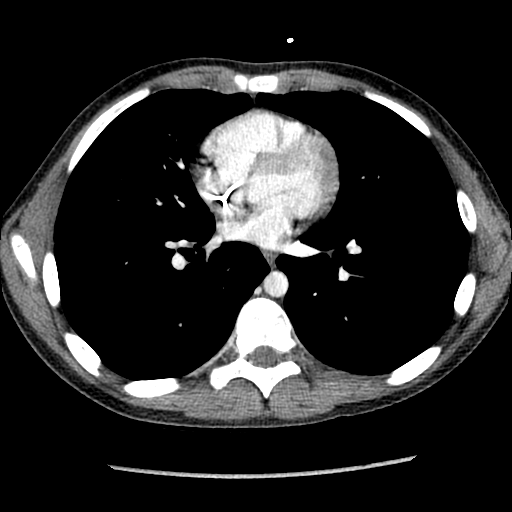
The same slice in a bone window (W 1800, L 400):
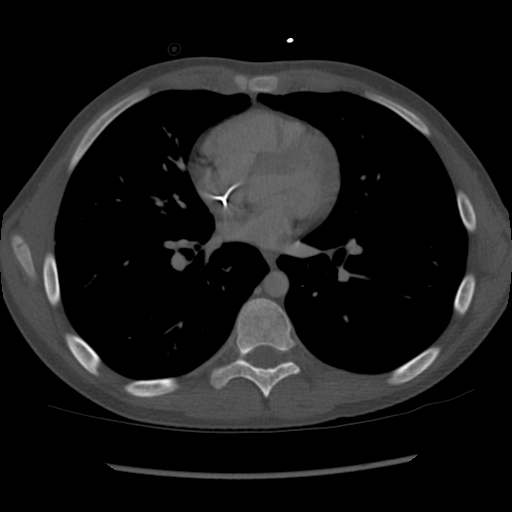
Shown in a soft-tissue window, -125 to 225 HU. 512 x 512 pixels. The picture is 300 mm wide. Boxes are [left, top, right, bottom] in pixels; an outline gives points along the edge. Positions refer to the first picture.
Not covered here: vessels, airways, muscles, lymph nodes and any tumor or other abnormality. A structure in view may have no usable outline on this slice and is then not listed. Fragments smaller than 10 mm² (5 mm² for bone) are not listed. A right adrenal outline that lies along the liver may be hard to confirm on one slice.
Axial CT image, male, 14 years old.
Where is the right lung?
Outline 164,90 209,90 227,96 247,95 247,108 205,130 193,144 186,161 181,157 168,158 179,169 188,172 195,191 213,217 215,227 200,248 203,260 206,263 225,242 243,242 259,251 269,270 239,308 227,338 209,358 175,377 132,379 109,367 66,316 54,253 54,230 70,176 94,141 124,111 with a hole 174,193 185,203 184,208 173,198 with a hole 154,195 164,202 162,206 154,203 with a hole 182,238 197,243 193,249 181,250 190,263 178,271 169,262 173,252 163,243 167,239.
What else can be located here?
- Heart: outline 254,109 278,112 311,126 329,142 337,161 337,191 327,210 278,249 226,234 194,183 196,158 206,137 229,118
- Spinal canal: [251, 346, 277, 369]
- Left lung: outline 293,92 349,92 384,106 427,139 441,160 455,193 459,218 467,233 467,257 465,272 453,296 451,317 430,345 383,373 356,373 319,359 298,336 284,306 290,280 276,261 282,254 295,258 325,254 332,258 336,247 319,249 305,243 303,238 328,217 340,191 340,162 327,136 307,121 273,109 257,99 260,94 283,96 with a hole 351,237 363,251 346,257 342,246 with a hole 342,263 349,271 365,275 368,279 351,278 339,282 337,266
- Esophagus: [264, 251, 276, 264]
- Bones: outline 15,235 20,236 29,248 35,272 33,276 29,276 27,274 16,257 14,249 12,247 12,238; [43, 254, 59, 304]; outline 68,334 80,338 98,356 99,361 96,368 96,375 89,372 74,357 66,341 65,337; outline 142,90 147,90 147,94 126,107 116,115 100,131 71,168 71,157 88,128 104,112 127,97; [125, 378, 177, 397]; outline 237,359 245,360 253,366 265,369 275,367 283,362 291,361 299,368 299,371 278,381 272,387 267,396 263,394 253,381 240,375 231,378 220,388 215,387 211,383 212,372 215,369 234,362; [235, 76, 277, 91]; [236, 298, 294, 355]; outline 366,93 381,96 412,112 427,126 429,133 425,134 397,112 388,106 370,98; outline 430,348 438,348 439,352 435,359 422,372 402,383 393,384 388,381 398,368; [454, 275, 475, 314]; outline 459,192 462,192 468,198 475,212 476,223 475,228 473,230 467,228 460,215 457,199
- Skin surface: outline 194,57 246,62 323,60 366,68 424,99 468,145 510,215 510,298 481,342 447,375 404,401 362,415 293,427 201,429 146,423 118,415 66,383 33,350 1,297 2,215 67,126 95,98 138,70 170,60